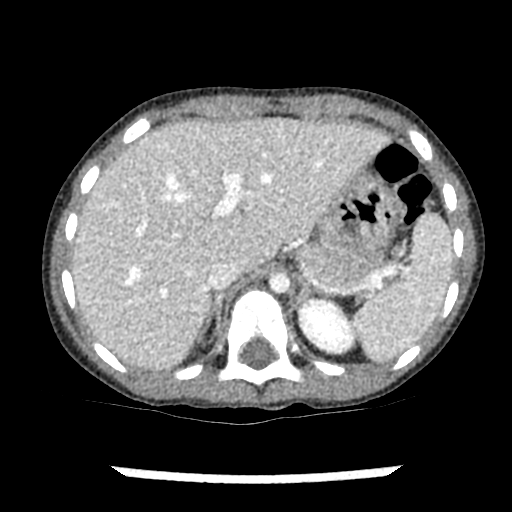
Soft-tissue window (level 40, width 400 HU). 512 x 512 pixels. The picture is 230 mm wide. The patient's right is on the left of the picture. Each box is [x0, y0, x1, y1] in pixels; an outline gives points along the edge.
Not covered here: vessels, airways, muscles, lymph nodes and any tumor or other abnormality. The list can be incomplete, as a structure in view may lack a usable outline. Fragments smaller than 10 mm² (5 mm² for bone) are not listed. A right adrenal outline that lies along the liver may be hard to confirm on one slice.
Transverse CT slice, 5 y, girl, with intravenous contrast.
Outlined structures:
[{"structure": "spinal canal", "location": ["[242, 337, 273, 370]"]},
{"structure": "liver", "location": ["outline 260,118 348,124 383,134 391,140 344,183 307,235 290,239 268,260 245,274 230,263 217,263 210,268 204,278 210,297 207,313 187,355 176,366 152,371 128,364 89,328 72,276 71,260 76,235 96,182 130,146 167,126 194,121 223,123"]},
{"structure": "spleen", "location": ["outline 427,212 437,214 451,236 453,263 445,297 434,319 415,343 398,355 375,361 362,347 350,317 409,272 413,231 417,220"]},
{"structure": "stomach", "location": ["outline 364,169 378,176 393,195 398,210 395,230 389,246 377,253 368,255 339,252 317,239 314,229 338,193"]},
{"structure": "pancreas", "location": ["[302, 243, 376, 286]", "[355, 289, 369, 304]", "[382, 278, 391, 285]"]},
{"structure": "large intestine", "location": ["outline 393,142 402,144 417,157 433,184 433,192 427,203 428,208 405,229 399,226 400,207 394,192 373,167 373,160 377,153"]},
{"structure": "right adrenal gland", "location": ["outline 220,295 222,297 222,307 221,321 218,332 213,341 208,344 208,341 217,326 217,316 215,313 208,324 203,340 200,343 198,343 196,342 196,339 208,317 213,302"]},
{"structure": "left adrenal gland", "location": ["[293, 275, 324, 308]"]},
{"structure": "left kidney", "location": ["[298, 297, 355, 354]"]},
{"structure": "bones", "location": ["[62, 270, 74, 307]", "[65, 213, 77, 240]", "[81, 166, 99, 193]", "[94, 343, 125, 371]", "[123, 119, 149, 143]", "[176, 365, 201, 379]", "outline 251,293 263,293 277,302 280,307 287,332 286,354 290,364 299,371 297,381 284,377 272,377 258,384 242,378 220,378 220,373 228,364 227,336 232,313 237,304 with a hole 260,332 271,342 280,357 263,369 255,370 238,362 237,353 244,342", "[315, 362, 343, 375]", "[394, 346, 419, 369]", "[410, 131, 431, 159]", "[443, 183, 456, 210]", "[443, 282, 458, 316]", "[453, 229, 463, 256]"]},
{"structure": "skin surface", "location": ["outline 214,86 333,86 380,94 417,115 458,163 471,187 481,217 484,234 481,276 463,318 442,349 396,389 364,403 337,408 257,410 149,405 130,399 100,381 82,367 60,342 46,308 42,254 50,212 68,175 89,147 136,106 170,92"]}]